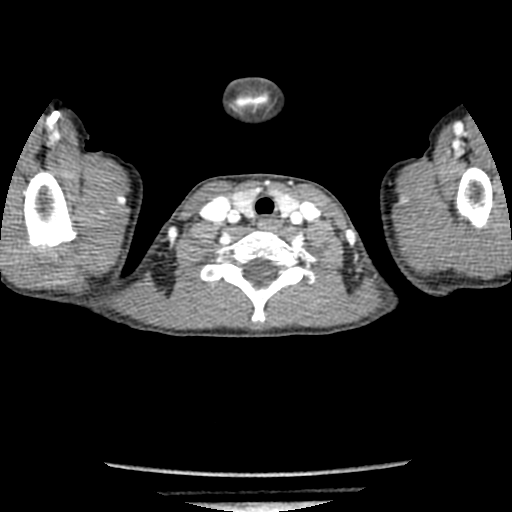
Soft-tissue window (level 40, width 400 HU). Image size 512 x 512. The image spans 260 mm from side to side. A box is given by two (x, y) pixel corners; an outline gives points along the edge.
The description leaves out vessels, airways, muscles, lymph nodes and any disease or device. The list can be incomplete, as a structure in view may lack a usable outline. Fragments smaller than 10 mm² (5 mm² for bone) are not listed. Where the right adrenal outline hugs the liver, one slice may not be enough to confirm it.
Axial CT, boy aged 8, with intravenous and oral contrast.
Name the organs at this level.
Spinal canal and esophagus.
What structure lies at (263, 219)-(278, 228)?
Esophagus.
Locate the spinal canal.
Outline (260, 259) (272, 262) (275, 266) (276, 272) (274, 277) (268, 281) (254, 282) (246, 274) (244, 267) (248, 262).
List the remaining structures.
- Skeleton: outline (41, 173) (48, 173) (59, 186) (66, 203) (71, 228) (75, 232) (75, 236) (69, 241) (62, 241) (53, 246) (47, 244) (34, 246) (30, 243) (24, 215) (24, 192) (31, 180); outline (256, 231) (271, 232) (291, 250) (312, 262) (308, 270) (314, 276) (314, 280) (310, 282) (310, 277) (304, 273) (299, 281) (284, 286) (271, 295) (262, 308) (263, 321) (252, 320) (255, 306) (239, 287) (226, 281) (222, 275) (213, 281) (201, 277) (201, 271) (207, 265) (230, 263) (240, 268) (241, 276) (258, 291) (267, 289) (281, 275) (280, 271) (295, 266) (278, 264) (263, 256) (253, 257) (245, 262) (235, 258) (236, 253) (233, 246) (242, 238); outline (472, 168) (480, 170) (487, 176) (492, 190) (492, 206) (485, 223) (480, 226) (473, 223) (468, 216) (459, 210) (457, 206) (457, 192) (462, 176) (466, 171)
- Outer skin contour: outline (56, 104) (67, 107) (77, 116) (95, 148) (121, 158) (137, 172) (142, 185) (134, 240) (137, 252) (146, 247) (185, 196) (205, 180) (235, 174) (292, 176) (318, 184) (337, 199) (371, 256) (394, 285) (395, 304) (370, 323) (329, 334) (175, 336) (129, 327) (74, 305) (23, 295) (1, 284) (1, 209) (30, 135) (43, 114); outline (243, 78) (260, 78) (272, 83) (279, 90) (282, 103) (279, 111) (272, 118) (260, 123) (245, 123) (237, 120) (227, 111) (224, 104) (225, 92) (232, 83); outline (453, 111) (466, 114) (477, 128) (510, 209) (510, 282) (496, 287) (434, 295) (408, 283) (394, 267) (383, 236) (379, 196) (387, 172) (397, 163) (418, 154) (435, 125)